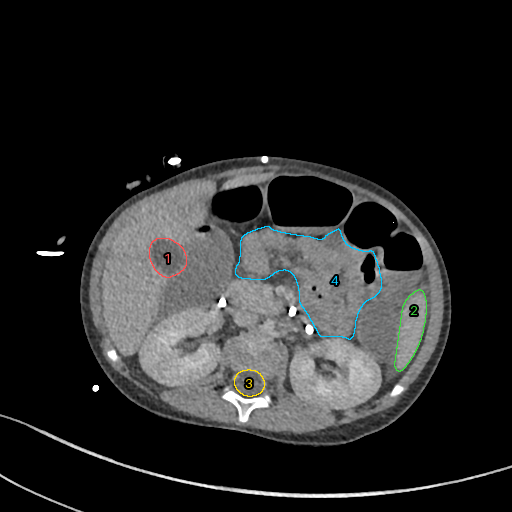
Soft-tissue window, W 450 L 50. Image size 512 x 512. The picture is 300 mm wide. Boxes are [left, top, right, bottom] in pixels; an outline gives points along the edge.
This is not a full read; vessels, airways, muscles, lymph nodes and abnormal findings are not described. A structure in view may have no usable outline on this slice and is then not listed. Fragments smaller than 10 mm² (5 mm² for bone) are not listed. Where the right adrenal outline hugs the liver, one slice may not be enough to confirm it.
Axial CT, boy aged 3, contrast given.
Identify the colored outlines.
1: gallbladder
2: spleen
3: spinal canal
4: small intestine
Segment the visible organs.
- Spinal canal: [234, 369, 264, 396]
- Liver: outline 206,181 215,182 215,188 201,218 184,239 180,242 168,235 158,235 147,246 146,256 153,271 166,282 157,309 136,351 130,356 123,355 108,332 101,297 102,271 112,243 119,231 153,201; outline 265,171 272,171 273,174 261,181 224,189 220,188 222,183 229,178
- Gallbladder: [149, 238, 186, 277]
- Spleen: [394, 289, 426, 371]
- Pancreas: [226, 280, 283, 314]
- Duodenum: [212, 292, 234, 314]; [280, 302, 307, 332]
- Small intestine: outline 264,226 318,239 338,228 351,247 373,251 381,288 360,308 350,339 318,334 299,302 298,286 289,271 279,270 265,279 241,278 235,274 241,237
- Large intestine: outline 202,222 210,222 228,235 234,254 231,278 211,298 208,306 189,307 172,312 152,325 168,281 182,273 188,266 188,253 183,242; outline 280,172 321,176 379,202 392,210 401,226 419,240 424,256 423,273 418,285 401,301 394,348 387,362 379,361 366,351 357,336 362,309 380,294 383,286 374,249 350,245 340,225 320,234 277,229 270,223 265,208 254,221 244,225 220,223 210,215 209,205 216,191 251,184 265,185
- Right kidney: outline 196,308 206,308 220,313 222,323 212,333 186,337 178,345 184,354 190,356 201,343 212,342 220,349 219,360 207,375 193,383 181,386 161,384 141,367 138,359 140,347 148,333 159,322 174,314
- Left kidney: outline 328,338 351,342 380,367 380,386 369,399 352,407 330,409 308,404 296,395 289,375 294,353 312,342
- Bones: [109, 351, 116, 358]; outline 227,392 234,392 239,396 247,399 267,397 268,402 267,405 264,407 254,408 249,413 247,419 242,421 240,419 238,409 224,397 224,395; [392, 386, 401, 394]
- Skin surface: outline 248,156 301,160 370,180 392,194 416,216 443,260 449,282 451,315 441,357 423,390 400,416 385,427 354,441 331,446 293,445 241,431 200,427 160,417 136,404 107,378 86,336 80,306 82,269 92,240 112,212 131,194 150,189 180,173 209,162